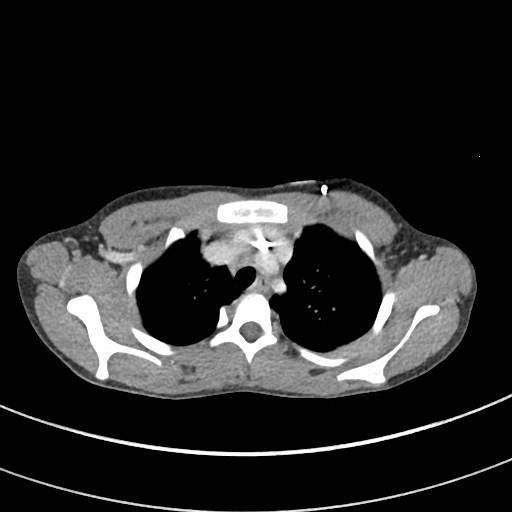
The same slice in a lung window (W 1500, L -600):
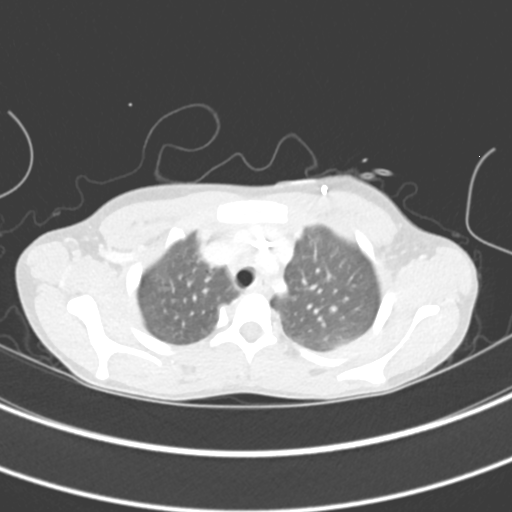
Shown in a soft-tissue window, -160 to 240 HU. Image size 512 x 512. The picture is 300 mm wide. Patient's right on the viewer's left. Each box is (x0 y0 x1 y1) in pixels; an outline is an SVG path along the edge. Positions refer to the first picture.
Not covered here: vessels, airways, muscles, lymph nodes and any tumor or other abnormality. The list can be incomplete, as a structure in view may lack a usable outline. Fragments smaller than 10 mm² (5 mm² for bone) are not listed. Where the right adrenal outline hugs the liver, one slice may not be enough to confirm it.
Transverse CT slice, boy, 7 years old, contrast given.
Anatomy:
Spinal canal at (241 321 261 339). Right lung at outline M192 232L198 241L200 258L211 268L224 267L232 278L239 270L251 268L254 276L235 298L218 308L217 321L209 334L198 341L177 345L155 337L146 328L137 290L143 273L174 243Z. The left lung is at outline M318 225L357 245L373 266L380 292L379 306L370 327L354 339L325 351L310 349L290 338L282 328L280 314L270 305L272 297H281L288 290L284 270L294 255L296 241L305 228Z. The esophagus is at (256 276 270 290). The bones are at outline M84 295L89 296L95 302L103 332L109 339L120 345L146 352L158 359L160 364L158 365L151 360L134 354L114 352L106 362L108 376L103 379L97 377L96 373L99 366V358L90 342L86 325L80 318L70 313L67 309V304L70 300Z; (126 264 141 292); outline M133 328L165 344L169 348L171 353L160 354L146 347L134 335L132 331Z; (166 227 183 244); outline M251 294H259L266 300L270 312L269 319L271 333L276 341L260 348L252 356L250 361H248L243 350L237 344L230 341H224L212 345L211 342L219 333L225 331L232 324L239 304L245 297Z with a hole M247 321L257 322L265 332L261 337L250 344L238 332L239 327Z; (217 200 287 222); (218 308 227 326); outline M301 350H305L324 358L342 359L343 361L334 366L320 365L304 357L302 355Z; outline M423 305H436L438 306L439 310L437 313L426 316L421 319L415 325L407 339L383 367L382 373L384 380L382 382L373 383L365 379L358 378H347L342 380L338 379L337 377L340 374L348 370L371 363L389 353L395 348L410 328L416 312Z; (356 232 373 257); outline M390 293L394 295V301L391 306V310L381 328L377 332H375L374 324L380 306L384 297Z. Skin surface at outline M332 177L351 178L376 190L412 225L457 246L473 266L475 298L463 336L438 365L395 389L342 399L247 392L193 399H158L107 391L90 384L65 365L38 336L26 314L17 283L18 264L25 251L46 234L87 219L124 194L168 185L262 187Z.